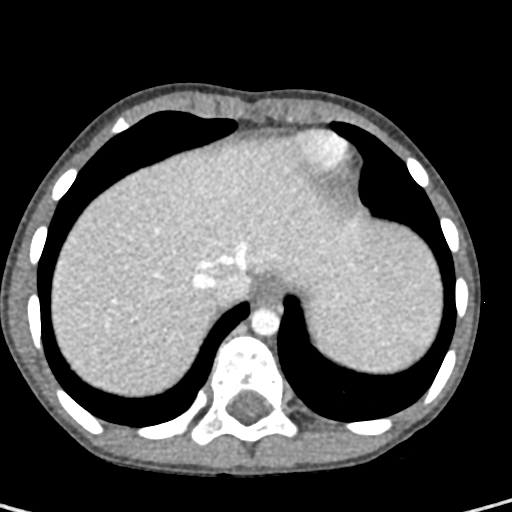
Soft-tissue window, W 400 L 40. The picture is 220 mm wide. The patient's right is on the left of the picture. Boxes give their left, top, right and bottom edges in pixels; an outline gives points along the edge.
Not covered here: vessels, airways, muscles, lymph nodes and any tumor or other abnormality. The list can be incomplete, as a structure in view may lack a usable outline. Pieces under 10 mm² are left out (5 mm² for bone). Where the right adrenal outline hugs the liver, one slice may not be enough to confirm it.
Axial CT image, 6-year-old male, contrast given.
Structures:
| Structure | Location |
|---|---|
| Right lung | outline (159, 112) (182, 112) (202, 120) (230, 120) (234, 127) (226, 135) (174, 151) (122, 175) (94, 195) (75, 216) (59, 246) (49, 280) (49, 325) (57, 351) (71, 373) (102, 394) (125, 400) (155, 398) (184, 379) (212, 329) (225, 314) (244, 303) (248, 311) (217, 344) (207, 376) (186, 409) (151, 425) (129, 425) (109, 421) (89, 411) (54, 374) (42, 338) (38, 267) (56, 209) (82, 169) (115, 136); 24.6 cm² |
| Liver | outline (260, 137) (271, 138) (274, 157) (329, 214) (393, 224) (416, 236) (426, 247) (437, 269) (441, 299) (437, 325) (424, 351) (420, 355) (420, 330) (414, 311) (407, 300) (389, 285) (377, 284) (352, 295) (321, 300) (274, 272) (235, 272) (223, 276) (216, 283) (213, 319) (187, 367) (171, 384) (151, 393) (122, 394) (89, 382) (65, 356) (56, 335) (53, 313) (58, 261) (84, 212) (108, 189) (134, 174) (180, 156); 97.6 cm² |
| Spinal canal | outline (242, 392) (256, 393) (265, 400) (266, 411) (261, 418) (252, 422) (243, 422) (237, 419) (232, 414) (231, 402) (235, 396) |
| Esophagus | left=256, top=282, right=279, bottom=304 |
| Heart | outline (314, 129) (336, 134) (357, 152) (357, 196) (354, 204) (342, 213) (329, 211) (274, 153) (273, 144) (279, 137); 8.9 cm² |
| Left lung | outline (335, 122) (370, 134) (405, 165) (437, 217) (453, 264) (453, 332) (431, 382) (413, 402) (398, 411) (355, 421) (322, 415) (290, 384) (278, 352) (285, 300) (291, 297) (297, 301) (307, 342) (324, 360) (348, 372) (379, 377) (407, 372) (426, 357) (440, 333) (446, 304) (442, 271) (432, 246) (411, 225) (376, 215) (363, 201) (361, 183) (366, 163) (356, 145) (333, 127); 26.4 cm² |
| Spleen | outline (376, 286) (387, 286) (402, 297) (413, 313) (418, 330) (419, 351) (415, 359) (405, 367) (389, 372) (357, 369) (335, 360) (318, 344) (308, 322) (311, 306) (351, 298); 13.4 cm² |
| Bones | left=28, top=295, right=40, bottom=347; left=30, top=227, right=46, bottom=263; left=52, top=169, right=75, bottom=199; outline (59, 390) (64, 392) (97, 421) (101, 428) (101, 431) (99, 433) (92, 433) (87, 430) (68, 413) (61, 404) (57, 395) (57, 392); left=112, top=118, right=128, bottom=131; outline (200, 391) (202, 391) (205, 395) (205, 403) (192, 416) (182, 432) (159, 439) (147, 438) (139, 433) (139, 431) (143, 428) (168, 422) (185, 413) (193, 405); outline (241, 336) (258, 340) (270, 352) (282, 381) (280, 410) (295, 427) (295, 432) (290, 436) (267, 434) (252, 441) (222, 433) (199, 444) (193, 439) (192, 431) (212, 406) (214, 391) (211, 384) (220, 349) with a hole (242, 388) (256, 390) (275, 409) (250, 426) (242, 425) (224, 409) (231, 397); left=347, top=419, right=390, bottom=434; left=407, top=158, right=428, bottom=186; outline (450, 351) (453, 351) (455, 356) (455, 361) (452, 370) (446, 382) (437, 395) (431, 401) (426, 403) (425, 400) (430, 388) (446, 355); left=441, top=218, right=458, bottom=251; left=456, top=278, right=467, bottom=315 |
| Skin surface | outline (178, 83) (203, 83) (244, 90) (318, 90) (359, 102) (386, 118) (408, 138) (437, 173) (453, 199) (469, 234) (479, 276) (479, 311) (471, 352) (457, 386) (440, 411) (411, 436) (374, 460) (339, 471) (271, 477) (178, 475) (113, 464) (85, 449) (54, 419) (2, 343) (1, 263) (43, 179) (81, 132) (112, 105) (142, 90) |